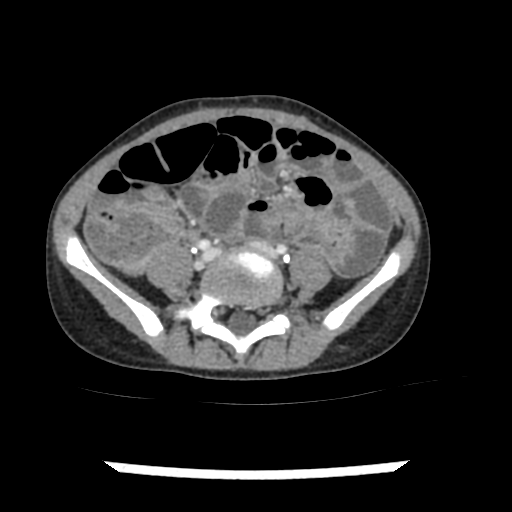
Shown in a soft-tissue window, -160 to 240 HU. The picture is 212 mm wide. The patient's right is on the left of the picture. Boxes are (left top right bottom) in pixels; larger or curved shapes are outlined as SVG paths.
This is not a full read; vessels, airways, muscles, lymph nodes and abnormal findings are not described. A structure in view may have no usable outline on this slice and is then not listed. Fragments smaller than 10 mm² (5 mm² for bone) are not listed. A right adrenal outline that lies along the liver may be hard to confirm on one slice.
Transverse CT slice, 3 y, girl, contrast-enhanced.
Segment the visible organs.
Large intestine: outline M228 114H244L270 121L273 124L271 139L251 151L234 136L219 132L200 165L187 179L176 184H154L165 188L177 206L184 223L180 239L155 248L147 257L143 271L137 275H127L101 261L90 249L83 232L86 205L101 176L112 167L116 169L120 155L132 146Z; outline M279 209L314 213L326 212L337 218L346 220L349 223V232L343 251L340 254L332 252L318 237L311 233L301 232L288 235L279 227L264 221L263 217L267 213Z
Small intestine: outline M279 123L313 130L342 145L363 165L385 198L392 214L391 232L377 264L365 275L356 278L340 275L320 251L286 242H279L274 247L249 237L236 245L226 243L205 232L180 209L177 191L200 168L220 134L231 136L253 154L273 140Z with a hole M278 205L328 209L348 217L353 225L346 252L342 256H334L312 236L285 237L278 229L265 225L260 220L261 215Z
Skeleton: outline M74 237L79 242L93 266L112 285L128 297L147 307L155 314L162 326V329L156 335L148 334L132 309L105 284L94 276L68 262L66 259V247L68 240Z; outline M204 295L219 301V303L211 308L210 317L212 320L216 324L226 328L237 339L246 337L256 328L272 320L279 314L287 318L289 325L283 333L264 336L251 343L244 352H238L229 342L204 333L200 327L194 328L192 321L188 316L180 315L181 311H187L194 307Z; (238 252 272 276); outline M393 253L399 256V265L397 272L389 279L375 287L362 298L349 311L343 321L336 328L330 329L324 323V320L328 314L367 285L380 271L388 258Z
Outer skin contour: outline M252 95L286 97L314 108L373 148L410 185L426 218L430 246L427 286L410 327L392 347L360 365L274 380L227 381L141 370L110 363L87 352L61 327L47 289V227L61 190L98 153L138 122L166 106L196 98Z